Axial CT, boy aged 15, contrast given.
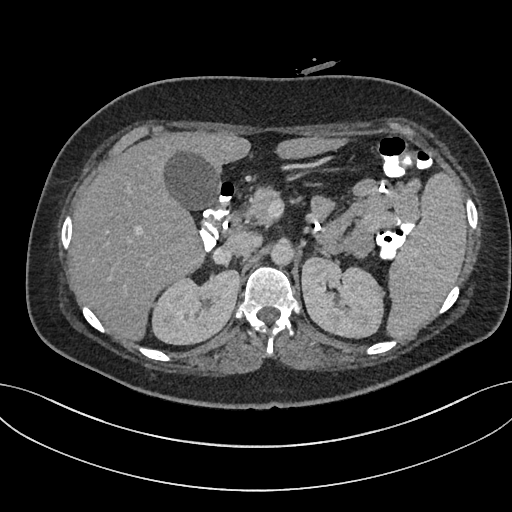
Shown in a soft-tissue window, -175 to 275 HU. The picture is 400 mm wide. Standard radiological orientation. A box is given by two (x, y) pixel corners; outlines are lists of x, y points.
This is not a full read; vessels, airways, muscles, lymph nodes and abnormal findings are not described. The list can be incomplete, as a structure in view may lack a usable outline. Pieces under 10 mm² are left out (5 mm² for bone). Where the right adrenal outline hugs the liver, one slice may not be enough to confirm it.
Structures:
[{"structure": "spinal canal", "location": ["(257, 306)-(279, 323)"]},
{"structure": "liver", "location": ["outline (198, 132) (238, 136) (249, 143) (249, 149) (243, 157) (223, 163) (220, 172) (208, 156) (185, 147) (174, 149) (161, 163) (162, 189) (191, 217) (204, 256) (199, 267) (171, 282) (154, 297) (142, 338) (129, 339) (103, 323) (80, 291) (73, 259) (74, 215) (91, 181) (117, 156) (150, 138)", "(277, 138)-(348, 158)"]},
{"structure": "gallbladder", "location": ["outline (179, 149) (191, 150) (205, 156) (212, 162) (217, 171) (219, 180) (217, 195) (214, 201) (203, 209) (187, 209) (181, 206) (164, 189) (162, 166) (169, 156)"]},
{"structure": "spleen", "location": ["outline (440, 171) (452, 181) (463, 203) (466, 235) (462, 262) (439, 306) (407, 336) (397, 339) (386, 329) (392, 305) (388, 289) (389, 268) (421, 219) (421, 195) (428, 179)"]},
{"structure": "pancreas", "location": ["(251, 186)-(280, 226)"]},
{"structure": "duodenum", "location": ["(221, 209)-(242, 238)"]},
{"structure": "small intestine", "location": ["outline (412, 177) (417, 177) (422, 184) (417, 195) (419, 218) (414, 222) (405, 221) (394, 213) (393, 227) (376, 229) (373, 233) (374, 247) (360, 259) (346, 251) (328, 253) (304, 221) (306, 214) (312, 210) (310, 202) (313, 195) (326, 197) (335, 203) (325, 220) (330, 223) (355, 200) (352, 189) (358, 181) (386, 178) (394, 184) (398, 181) (407, 183)"]},
{"structure": "large intestine", "location": ["outline (225, 180) (232, 181) (235, 187) (234, 194) (230, 200) (231, 210) (221, 220) (219, 238) (216, 244) (208, 252) (206, 252) (198, 228) (204, 211) (214, 204) (219, 194) (220, 184)", "outline (395, 215) (398, 216) (403, 222) (414, 223) (415, 226) (405, 237) (393, 257) (390, 260) (386, 260) (381, 258) (379, 255) (381, 247) (376, 242) (375, 232) (379, 229) (392, 229) (395, 226)", "(377, 135)-(432, 177)"]},
{"structure": "right kidney", "location": ["outline (225, 270) (237, 272) (238, 289) (233, 309) (222, 328) (209, 338) (192, 344) (171, 344) (158, 339) (152, 329) (152, 316) (162, 294) (175, 282) (184, 278) (201, 286)"]},
{"structure": "left kidney", "location": ["outline (310, 257) (326, 259) (342, 272) (357, 267) (370, 274) (382, 296) (382, 316) (375, 332) (362, 338) (346, 337) (320, 327) (313, 320) (304, 301) (301, 283) (302, 268)"]},
{"structure": "bones", "location": ["(61, 218)-(71, 247)", "outline (85, 307) (97, 318) (104, 329) (103, 331) (94, 327) (86, 319) (83, 313) (83, 309)", "outline (141, 348) (160, 351) (166, 355) (168, 359) (163, 360) (148, 357) (140, 350)", "outline (260, 268) (278, 270) (287, 278) (292, 291) (291, 295) (298, 307) (297, 311) (293, 308) (288, 316) (289, 328) (285, 326) (275, 334) (272, 331) (278, 327) (276, 321) (280, 317) (281, 312) (272, 304) (263, 304) (256, 312) (256, 317) (263, 322) (263, 325) (258, 329) (249, 322) (243, 311) (239, 317) (236, 316) (245, 300) (248, 279)", "(267, 338)-(272, 353)", "(368, 342)-(395, 353)", "outline (455, 287) (457, 287) (458, 289) (458, 294) (455, 301) (447, 309) (441, 312) (440, 310) (448, 294)", "(467, 200)-(477, 227)"]},
{"structure": "skin surface", "location": ["outline (315, 68) (347, 76) (380, 78) (408, 86) (442, 106) (475, 139) (491, 166) (510, 217) (510, 303) (495, 330) (479, 343) (380, 389) (319, 405) (270, 409) (216, 409) (152, 397) (71, 361) (47, 345) (34, 328) (28, 312) (26, 258) (32, 223) (46, 179) (56, 157) (75, 131) (114, 99) (152, 82) (192, 76) (288, 78)"]}]